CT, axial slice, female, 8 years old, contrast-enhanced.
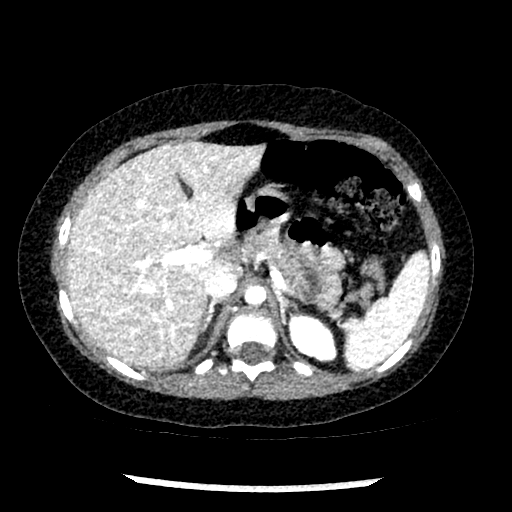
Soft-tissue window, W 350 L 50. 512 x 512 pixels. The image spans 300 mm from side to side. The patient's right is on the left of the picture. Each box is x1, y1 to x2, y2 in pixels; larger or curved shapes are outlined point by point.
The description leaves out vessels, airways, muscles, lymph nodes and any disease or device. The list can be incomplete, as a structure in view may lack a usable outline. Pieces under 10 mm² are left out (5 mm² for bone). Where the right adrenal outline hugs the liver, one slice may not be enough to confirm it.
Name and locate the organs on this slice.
- Liver: outline [180, 142, 232, 146, 261, 143, 265, 148, 242, 184, 232, 214, 232, 240, 241, 267, 240, 276, 236, 278, 223, 271, 212, 273, 205, 282, 205, 306, 187, 357, 175, 366, 146, 368, 105, 352, 79, 323, 67, 288, 67, 245, 80, 207, 101, 179, 139, 154]
- Spleen: outline [418, 250, 422, 250, 427, 256, 429, 282, 412, 330, 400, 346, 378, 364, 364, 370, 351, 369, 346, 363, 341, 322, 351, 316, 363, 317, 369, 307, 387, 295, 410, 257]
- Stomach: x1=250 y1=187 x2=296 y2=225
- Pancreas: outline [268, 227, 272, 227, 277, 231, 277, 237, 294, 271, 294, 276, 291, 279, 288, 279, 283, 274, 271, 256, 264, 249, 259, 247, 256, 243, 256, 235, 260, 231]; x1=328 y1=305 x2=342 y2=319
- Duodenum: x1=234 y1=197 x2=265 y2=243
- Small intestine: outline [301, 215, 313, 215, 320, 219, 346, 257, 346, 265, 339, 272, 341, 296, 336, 304, 324, 311, 297, 300, 288, 292, 288, 285, 297, 274, 281, 238, 288, 225]
- Large intestine: outline [279, 137, 333, 138, 376, 152, 397, 174, 407, 192, 407, 209, 399, 226, 392, 233, 381, 235, 369, 227, 358, 211, 332, 211, 310, 200, 293, 185, 264, 178, 258, 167, 268, 141]; outline [371, 252, 382, 253, 387, 258, 386, 289, 384, 293, 376, 300, 366, 307, 360, 308, 348, 302, 344, 298, 344, 294, 349, 290, 357, 288, 364, 281, 364, 277, 360, 271, 360, 264]
- Right adrenal gland: x1=200 y1=299 x2=216 y2=333
- Left adrenal gland: x1=277 y1=294 x2=298 y2=325
- Left kidney: x1=289 y1=313 x2=337 y2=361
- Bones: x1=59 y1=218 x2=70 y2=244; x1=59 y1=290 x2=72 y2=320; outline [109, 357, 124, 363, 135, 372, 141, 375, 143, 378, 136, 379, 118, 371, 108, 361, 107, 359]; x1=196 y1=360 x2=212 y2=374; x1=228 y1=314 x2=275 y2=348; outline [235, 360, 242, 361, 249, 366, 254, 366, 265, 361, 270, 361, 274, 367, 269, 371, 260, 371, 251, 380, 243, 371, 234, 371, 232, 369, 232, 365]; x1=294 y1=362 x2=311 y2=375; outline [409, 340, 411, 341, 411, 343, 406, 352, 394, 364, 384, 370, 379, 371, 378, 369, 382, 364, 396, 350]; x1=408 y1=184 x2=420 y2=200; x1=431 y1=245 x2=439 y2=274
- Skin surface: outline [201, 83, 287, 84, 337, 90, 399, 121, 419, 140, 440, 169, 455, 192, 469, 224, 473, 245, 471, 292, 463, 319, 450, 344, 433, 368, 407, 392, 367, 411, 319, 425, 197, 429, 131, 417, 108, 409, 80, 391, 54, 362, 26, 315, 18, 282, 18, 248, 32, 204, 69, 147, 93, 125, 152, 94]